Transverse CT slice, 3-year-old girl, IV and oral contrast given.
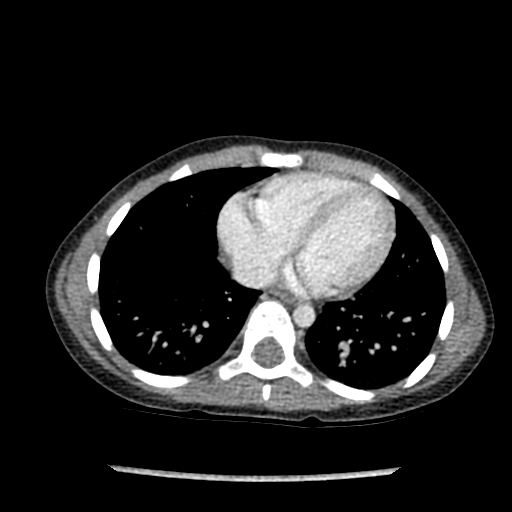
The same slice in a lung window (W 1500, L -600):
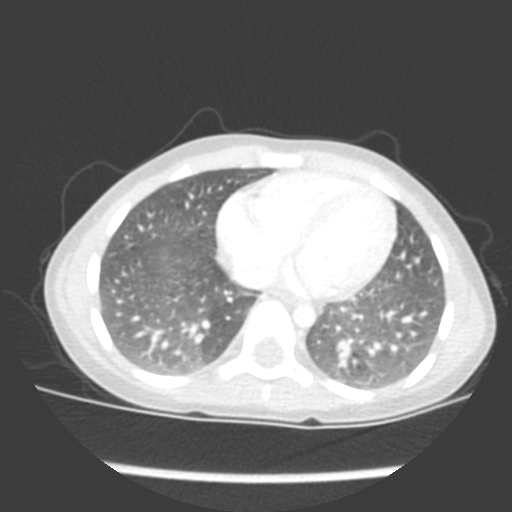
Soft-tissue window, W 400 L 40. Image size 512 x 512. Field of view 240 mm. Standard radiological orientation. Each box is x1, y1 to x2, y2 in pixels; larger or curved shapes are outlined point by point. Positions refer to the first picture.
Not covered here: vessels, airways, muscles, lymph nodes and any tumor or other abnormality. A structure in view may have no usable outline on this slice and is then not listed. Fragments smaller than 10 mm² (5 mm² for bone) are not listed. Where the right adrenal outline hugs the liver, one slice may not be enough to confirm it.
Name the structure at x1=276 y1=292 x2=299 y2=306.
Esophagus.
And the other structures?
Spinal canal: outline [268, 337, 272, 337, 280, 344, 284, 354, 284, 360, 274, 366, 267, 368, 263, 367, 255, 361, 250, 354, 257, 342]
Right lung: outline [234, 167, 273, 170, 233, 193, 220, 208, 215, 223, 217, 261, 236, 283, 256, 290, 257, 298, 235, 337, 215, 360, 185, 373, 163, 373, 143, 368, 118, 350, 101, 314, 98, 287, 100, 262, 106, 246, 128, 212, 160, 186, 206, 170] with a hole [193, 324, 202, 335, 197, 343, 188, 331]
Left lung: outline [395, 201, 412, 213, 431, 242, 443, 274, 445, 305, 426, 355, 409, 373, 378, 387, 358, 387, 330, 377, 321, 370, 311, 359, 305, 339, 328, 303, 353, 301, 382, 267, 396, 238] with a hole [347, 338, 353, 340, 352, 349, 346, 365, 341, 367, 336, 347, 340, 340]
Heart: outline [294, 170, 353, 178, 377, 189, 391, 204, 394, 235, 387, 254, 378, 269, 346, 295, 309, 298, 288, 290, 254, 288, 236, 281, 226, 267, 217, 238, 218, 218, 225, 202, 253, 184]
Bones: x1=87 y1=255 x2=99 y2=291; x1=91 y1=310 x2=110 y2=349; x1=107 y1=203 x2=129 y2=234; outline [137, 370, 141, 370, 160, 376, 178, 377, 185, 381, 181, 385, 172, 388, 159, 387, 151, 385, 138, 378, 135, 374]; x1=171 y1=165 x2=191 y2=179; outline [267, 301, 280, 305, 289, 317, 295, 337, 292, 347, 293, 358, 311, 375, 311, 382, 306, 386, 286, 375, 268, 378, 243, 371, 227, 379, 220, 376, 219, 369, 240, 355, 247, 324, 254, 310] with a hole [267, 335, 272, 335, 280, 343, 285, 355, 282, 363, 268, 369, 262, 368, 250, 357, 254, 345]; x1=262 y1=153 x2=301 y2=166; x1=263 y1=386 x2=270 y2=400; x1=329 y1=382 x2=371 y2=400; x1=370 y1=174 x2=398 y2=197; x1=406 y1=355 x2=434 y2=386; x1=432 y1=236 x2=448 y2=269; x1=439 y1=303 x2=453 y2=338
Skin surface: outline [224, 135, 327, 141, 361, 148, 403, 170, 435, 199, 469, 248, 493, 311, 489, 345, 477, 366, 455, 390, 433, 403, 388, 417, 361, 421, 286, 421, 169, 411, 139, 405, 107, 390, 75, 362, 54, 327, 46, 300, 46, 277, 56, 250, 96, 202, 129, 174, 180, 146]